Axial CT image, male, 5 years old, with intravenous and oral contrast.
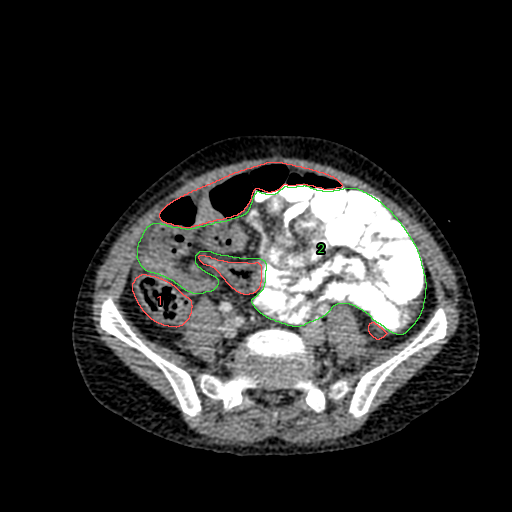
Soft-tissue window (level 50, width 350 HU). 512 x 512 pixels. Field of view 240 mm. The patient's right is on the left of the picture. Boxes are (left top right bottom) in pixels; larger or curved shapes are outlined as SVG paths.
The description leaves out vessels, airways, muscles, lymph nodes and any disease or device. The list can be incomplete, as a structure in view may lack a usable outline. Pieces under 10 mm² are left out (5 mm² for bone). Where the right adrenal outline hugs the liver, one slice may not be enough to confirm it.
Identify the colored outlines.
1: large intestine
2: small intestine
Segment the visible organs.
The small intestine is at outline M303 185L323 191L362 190L388 208L404 227L417 248L426 282L421 313L405 333L389 331L348 303H338L322 317L300 326L266 317L251 302L265 281L266 264L259 258L200 251L195 262L215 276L218 284L211 291L192 293L162 275L145 270L136 257L138 242L152 223L189 229L225 221L244 214L256 191L274 194L284 186Z. Large intestine: (132 274 192 327); outline M266 162H282L323 172L336 178L342 186L323 189L306 184H284L271 192L256 188L247 206L237 215L191 227L173 225L160 219V211L180 196L234 172Z; outline M199 255L210 256L218 260L228 262H258L261 265V282L259 288L255 292L249 294H243L236 291L213 267L203 264L198 258Z; (368 322 387 339). Skeleton: outline M108 299L111 300L129 329L149 350L188 374L200 406V409L194 415L191 416L182 409L170 381L164 371L153 360L141 350L131 346L102 328L100 325L102 305Z; outline M205 375L213 377L222 384H226L239 378H245L247 380L248 379L250 383L253 385L244 387L241 390V402L237 405L228 408L225 407L224 402L221 399L216 400L211 397H208L200 391L199 384L202 377Z; (247 330 303 356); (297 382 324 411); (330 379 349 398); outline M439 309H441L445 315V335L419 348L401 360L386 376L373 396L367 411L360 416H355L349 410L355 389L362 377L398 355L411 344L425 329Z. Outer skin contour: outline M256 134L323 138L369 158L402 184L424 207L461 265L479 330L475 367L456 393L388 437L354 448L305 455L246 456L197 449L158 437L113 413L91 394L80 375L72 342L74 309L88 264L107 232L144 190L189 155L219 140Z.